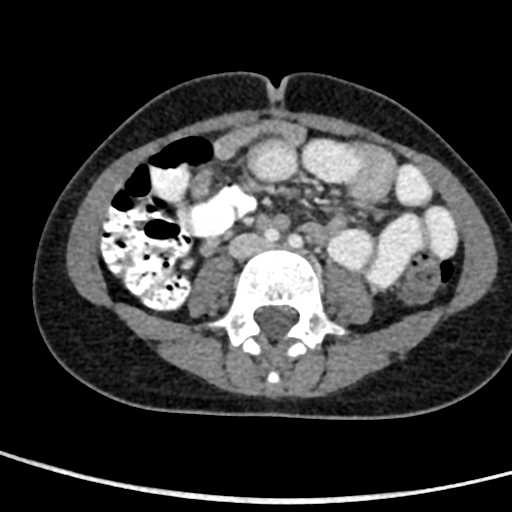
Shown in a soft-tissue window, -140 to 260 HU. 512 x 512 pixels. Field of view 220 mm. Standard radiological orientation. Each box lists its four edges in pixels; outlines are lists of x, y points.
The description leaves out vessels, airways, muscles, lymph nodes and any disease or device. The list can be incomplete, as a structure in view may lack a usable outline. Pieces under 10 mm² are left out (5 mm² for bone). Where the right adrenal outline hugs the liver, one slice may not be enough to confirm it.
Axial CT, female, 6 years old, contrast given.
Outlined structures:
[{"structure": "small intestine", "location": ["outline (258, 120) (303, 126) (307, 138) (323, 136) (373, 144) (387, 150) (399, 165) (415, 167) (431, 185) (431, 203) (444, 206) (455, 224) (455, 252) (442, 256) (429, 250) (418, 251) (407, 259) (401, 273) (389, 286) (371, 283) (361, 274) (342, 266) (310, 235) (298, 231) (299, 224) (312, 222) (324, 226) (340, 212) (346, 218) (348, 229) (356, 228) (374, 237) (401, 214) (412, 213) (419, 217) (424, 208) (401, 202) (393, 186) (375, 206) (362, 207) (351, 200) (346, 186) (324, 181) (302, 164) (288, 179) (264, 181) (264, 188) (252, 194) (256, 199) (255, 210) (238, 219) (224, 233) (206, 237) (192, 233) (175, 218) (175, 207) (157, 188) (149, 163) (150, 155) (162, 145) (183, 136) (215, 139)", "left=255, top=213, right=292, bottom=230"]},
{"structure": "large intestine", "location": ["outline (141, 161) (148, 163) (153, 186) (167, 200) (164, 213) (192, 237) (194, 264) (186, 272) (189, 289) (184, 301) (170, 310) (151, 307) (133, 294) (113, 273) (100, 248) (110, 200) (130, 170)", "outline (421, 252) (428, 252) (439, 258) (451, 261) (454, 265) (454, 271) (451, 279) (426, 303) (419, 306) (409, 306) (406, 305) (400, 297) (400, 290) (404, 283) (404, 271) (410, 259)"]},
{"structure": "bones", "location": ["outline (270, 250) (297, 254) (311, 266) (318, 280) (321, 310) (325, 318) (341, 328) (343, 333) (325, 333) (312, 348) (305, 344) (303, 353) (289, 355) (293, 345) (303, 342) (288, 336) (299, 321) (299, 312) (287, 304) (261, 305) (253, 312) (259, 331) (249, 336) (259, 346) (259, 352) (255, 354) (244, 351) (242, 342) (233, 345) (225, 326) (213, 325) (230, 311) (240, 276) (249, 261)"]},
{"structure": "skin surface", "location": ["outline (229, 71) (252, 72) (268, 77) (315, 72) (360, 84) (410, 110) (464, 159) (510, 210) (510, 363) (475, 392) (429, 415) (408, 419) (336, 420) (198, 415) (143, 409) (95, 391) (56, 360) (38, 328) (32, 299) (36, 251) (56, 200) (90, 154) (148, 101) (187, 80)"]}]